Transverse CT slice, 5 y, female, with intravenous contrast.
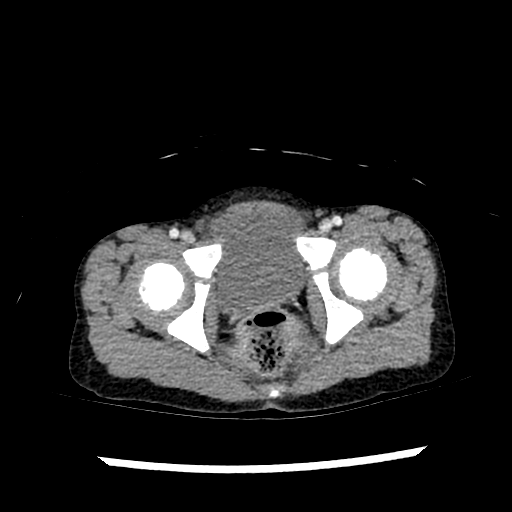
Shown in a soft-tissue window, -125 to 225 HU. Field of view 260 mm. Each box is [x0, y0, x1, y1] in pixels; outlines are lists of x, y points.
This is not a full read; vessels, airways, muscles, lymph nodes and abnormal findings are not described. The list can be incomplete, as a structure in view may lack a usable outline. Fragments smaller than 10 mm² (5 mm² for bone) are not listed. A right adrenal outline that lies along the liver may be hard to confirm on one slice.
Structures:
Urinary bladder: outline 245,202 284,204 303,218 306,230 294,242 303,278 298,289 286,299 224,313 218,308 214,289 214,277 223,248 213,226 226,208. Rectum at outline 267,309 285,310 296,316 303,325 303,337 293,359 280,375 271,379 257,377 246,368 236,353 233,333 236,324 244,317. Left femoral head at [338, 248, 387, 300]. The other bones are at [139, 263, 184, 310]; outline 197,282 209,286 202,315 202,327 208,346 204,351 201,351 177,338 169,333 167,329 169,324 192,306 195,298 195,284; [183, 244, 221, 277]; [296, 237, 335, 269]; outline 321,272 327,273 327,280 331,293 338,299 359,310 363,316 362,319 333,343 330,343 326,339 326,330 328,325 326,308 321,292 314,281 314,276. The outer skin contour is at outline 248,186 277,188 328,206 384,206 403,212 423,225 437,245 445,273 454,332 453,357 447,370 437,379 416,387 342,407 301,413 203,413 108,399 82,387 70,370 69,352 75,317 76,274 90,248 108,234 126,226 175,218 218,194.